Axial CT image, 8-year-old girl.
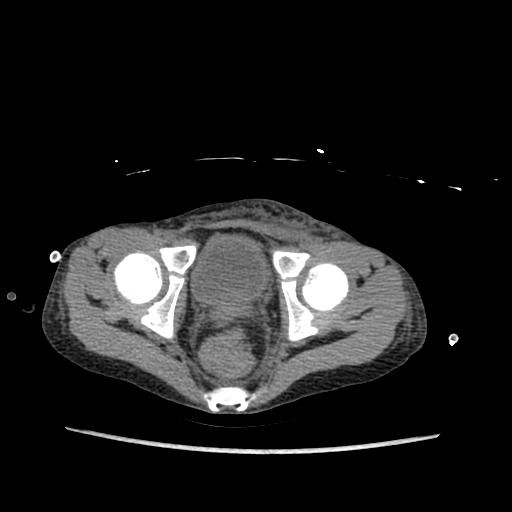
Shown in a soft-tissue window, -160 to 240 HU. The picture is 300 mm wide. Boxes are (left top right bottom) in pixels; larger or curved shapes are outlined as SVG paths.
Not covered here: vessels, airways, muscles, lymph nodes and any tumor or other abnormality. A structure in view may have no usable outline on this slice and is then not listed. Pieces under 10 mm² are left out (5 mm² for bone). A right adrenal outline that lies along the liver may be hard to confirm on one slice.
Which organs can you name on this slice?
Urinary bladder, rectum, uterus and cervix, right femoral head and left femoral head.
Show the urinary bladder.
Outline M221 233L248 236L263 252L268 280L262 294L252 301L211 304L199 301L192 293L191 279L198 259L207 241Z; about 15.6 cm² on this slice.
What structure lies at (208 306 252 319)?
Uterus and cervix.
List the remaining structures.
- Rectum: (197 325 257 379); about 8.4 cm² on this slice
- Right femoral head: (113 253 161 303); about 6.8 cm² on this slice
- Left femoral head: (302 264 348 309); about 5.8 cm² on this slice
- Other bones: outline M171 275L178 278H182L183 283L175 301L172 321V334L170 337H166L142 323L141 319L149 312L148 309L155 302H159L166 295L170 283L169 277Z; (160 245 195 273); (208 388 247 411); (273 251 309 277); outline M290 281H295V296L297 300L304 307L307 308L313 316L310 321V324L317 329L315 333L296 340L290 339L289 336V305L282 286L284 283Z
- Outer skin contour: outline M248 198L274 200L296 208L392 258L411 277L421 297L427 326L419 348L392 371L364 383L316 393L260 413L214 415L173 403L125 381L83 369L52 346L42 326V306L64 251L71 243L115 224L147 223L209 204Z